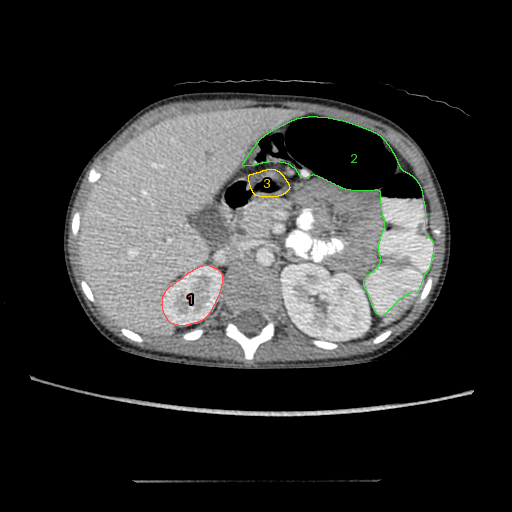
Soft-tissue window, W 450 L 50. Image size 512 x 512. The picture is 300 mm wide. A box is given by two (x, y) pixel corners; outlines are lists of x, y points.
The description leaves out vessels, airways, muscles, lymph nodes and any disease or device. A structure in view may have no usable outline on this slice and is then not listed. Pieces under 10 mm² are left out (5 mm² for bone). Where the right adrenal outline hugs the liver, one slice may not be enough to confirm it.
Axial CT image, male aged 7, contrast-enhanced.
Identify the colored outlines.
1: right kidney
2: large intestine
3: stomach
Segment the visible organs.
Spinal canal: (234, 309)-(264, 333)
Liver: outline (246, 108) (291, 109) (300, 113) (259, 135) (213, 195) (188, 212) (189, 225) (206, 244) (208, 255) (174, 277) (160, 293) (161, 316) (173, 331) (166, 335) (146, 335) (121, 325) (101, 306) (80, 260) (80, 227) (95, 184) (124, 145) (156, 124) (181, 115)
Gallbladder: (191, 205)-(225, 246)
Spleen: outline (406, 298) (409, 298) (411, 300) (411, 304) (407, 310) (393, 321) (383, 326) (381, 324) (381, 321)
Stomach: (248, 169)-(290, 196)
Pancreas: outline (270, 198) (286, 198) (292, 200) (293, 203) (289, 208) (279, 208) (273, 211) (271, 222) (271, 235) (269, 237) (259, 237) (249, 234) (244, 229) (241, 222) (242, 210) (254, 202)
Duodenum: outline (243, 176) (246, 176) (247, 186) (254, 198) (252, 202) (240, 211) (239, 215) (241, 227) (249, 237) (231, 241) (220, 207) (220, 199) (224, 188) (234, 180); (284, 229)-(313, 258)
Small intestine: outline (311, 178) (319, 178) (347, 192) (375, 191) (378, 194) (381, 228) (375, 243) (377, 262) (361, 278) (318, 263) (310, 257) (314, 237) (307, 229) (296, 224) (299, 209) (290, 192) (296, 185)
Large intestine: outline (308, 116) (343, 120) (377, 133) (389, 145) (400, 167) (421, 187) (426, 214) (425, 232) (433, 242) (431, 263) (417, 293) (412, 291) (405, 295) (384, 315) (375, 312) (363, 285) (365, 277) (380, 261) (378, 243) (384, 227) (380, 192) (376, 189) (345, 189) (313, 174) (300, 177) (293, 167) (284, 162) (242, 165) (265, 134) (291, 120)
Right kidney: outline (202, 265) (212, 266) (222, 274) (221, 289) (215, 304) (209, 314) (200, 321) (186, 325) (170, 323) (165, 317) (161, 305) (165, 290) (188, 272)
Left kidney: outline (292, 263) (318, 264) (325, 267) (330, 275) (346, 273) (352, 276) (361, 286) (369, 305) (370, 324) (367, 331) (361, 337) (344, 341) (318, 339) (301, 331) (288, 314) (280, 284) (282, 270)
Bones: (72, 213)-(79, 234); (81, 281)-(93, 300); (89, 170)-(100, 182); (122, 329)-(141, 341); (184, 330)-(202, 340); outline (270, 323) (273, 325) (273, 334) (268, 340) (258, 345) (250, 359) (246, 358) (242, 346) (236, 340) (227, 335) (227, 327) (229, 324) (232, 324) (245, 337) (251, 339) (258, 336) (262, 330); (314, 340)-(336, 349); (374, 331)-(390, 343); (421, 279)-(431, 299)
Skin surface: outline (209, 90) (297, 94) (335, 100) (386, 118) (407, 133) (420, 148) (445, 200) (449, 219) (449, 258) (443, 283) (430, 310) (393, 349) (370, 361) (327, 367) (242, 369) (191, 365) (124, 351) (111, 343) (87, 316) (72, 287) (64, 255) (66, 213) (76, 182) (96, 152) (138, 112) (168, 96)